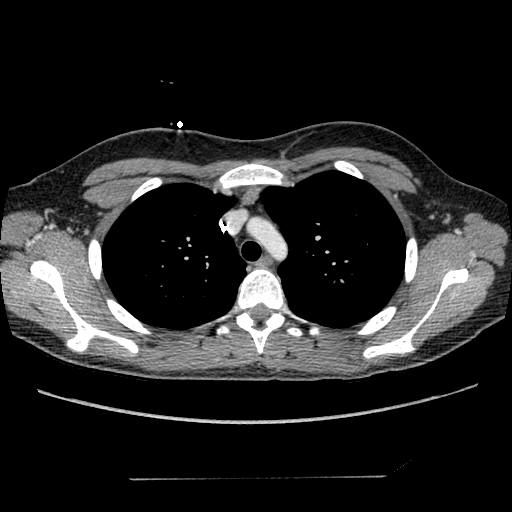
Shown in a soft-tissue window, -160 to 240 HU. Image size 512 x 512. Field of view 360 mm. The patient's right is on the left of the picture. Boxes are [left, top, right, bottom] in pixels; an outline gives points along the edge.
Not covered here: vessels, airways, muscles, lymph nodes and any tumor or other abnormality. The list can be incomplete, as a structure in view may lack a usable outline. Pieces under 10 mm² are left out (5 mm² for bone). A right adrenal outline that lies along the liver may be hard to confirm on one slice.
CT, axial slice, male, 15 years old, IV and oral contrast given.
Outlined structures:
| Structure | Location |
|---|---|
| Vertebral canal | outline 258,304 263,304 269,309 270,315 267,319 255,320 250,316 250,309 |
| Right lung | outline 170,184 193,184 214,195 233,199 217,225 222,234 225,232 232,239 245,263 245,274 229,309 213,319 182,329 152,325 133,315 114,294 102,263 106,236 123,212 147,192 |
| Left lung | outline 333,171 362,180 375,189 393,211 405,238 403,272 390,297 371,316 344,327 323,325 297,315 288,304 280,276 280,265 289,251 280,227 280,190 293,188 316,174 |
| Esophagus | [258, 254, 272, 266] |
| Bone | outline 37,261 47,262 54,266 59,272 62,279 62,287 66,301 86,323 96,329 107,332 110,335 131,340 136,345 137,351 134,353 115,340 97,334 94,334 89,338 87,345 83,350 79,351 71,348 67,343 78,333 76,323 60,300 55,296 52,297 54,295 54,289 47,282 32,275 30,268 32,264; outline 94,240 100,247 101,268 98,278 96,278 91,272 88,262 89,247; outline 109,300 112,300 121,306 137,320 148,333 142,333 133,330 116,319 108,306; outline 152,178 157,178 161,183 158,186 149,189 133,199 132,196 137,189; [218, 327, 227, 333]; outline 247,164 259,164 277,170 281,174 281,182 278,184 239,184 225,188 220,181 220,178 230,170; outline 243,313 246,313 251,318 253,321 251,327 258,331 261,331 267,327 266,321 273,314 278,313 283,317 282,323 268,334 263,349 260,353 257,350 251,334 247,330 240,327 237,323 237,317; outline 260,269 268,271 277,280 282,295 282,304 278,308 273,308 268,307 263,302 258,302 251,307 241,308 238,303 241,286 245,278 249,274 255,270; [289, 328, 301, 335]; outline 339,161 344,161 351,164 359,171 361,177 357,177 355,175 338,169 335,166 335,164; outline 389,307 394,308 394,313 388,322 379,329 369,334 361,334 359,332 374,316; outline 462,268 465,268 467,270 468,278 464,282 456,282 450,284 440,294 437,303 431,313 412,334 410,338 410,344 413,348 412,350 405,351 402,353 386,352 371,357 366,357 364,355 364,352 369,347 383,345 385,343 399,339 417,325 432,306 437,297 444,276 450,270 457,270; outline 412,239 416,245 417,263 415,273 413,277 408,281 406,279 405,272 406,247 410,240 |
| Body surface (skin) | outline 337,121 375,124 399,134 449,175 492,194 507,209 511,239 510,295 501,317 462,348 417,369 380,373 356,381 342,378 301,383 216,383 152,381 91,371 53,359 15,335 1,296 0,232 6,201 16,186 103,140 133,130 179,127 227,138 253,140 |